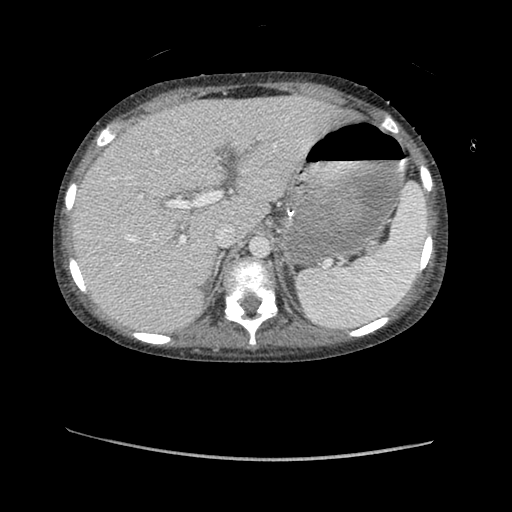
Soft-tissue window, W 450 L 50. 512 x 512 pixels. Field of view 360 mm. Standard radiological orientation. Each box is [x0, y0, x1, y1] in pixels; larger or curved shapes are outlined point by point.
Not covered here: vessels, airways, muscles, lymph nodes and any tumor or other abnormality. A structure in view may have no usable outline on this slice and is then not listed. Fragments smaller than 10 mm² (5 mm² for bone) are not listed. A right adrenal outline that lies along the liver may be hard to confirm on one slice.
Axial CT image, boy aged 12.
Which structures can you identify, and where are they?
[{"structure": "liver", "location": ["outline 284,95 306,96 337,104 368,119 332,126 309,144 282,195 270,206 259,224 230,248 221,247 217,251 202,287 201,310 193,320 174,331 156,333 132,328 111,316 88,287 72,238 76,196 92,163 122,132 160,110 208,99"], "area": "area 190.1 cm²"},
{"structure": "right adrenal", "location": ["outline 222,250 225,250 225,252 218,267 213,283 211,287 207,289 207,285"]},
{"structure": "vertebral canal", "location": ["[241, 297, 259, 312]"]},
{"structure": "stomach", "location": ["outline 360,121 373,122 391,133 405,150 405,168 391,216 378,237 357,253 315,265 291,265 282,255 278,237 281,201 311,146 328,131"], "area": "area 67.3 cm²"},
{"structure": "spleen", "location": ["outline 411,180 420,186 423,194 426,230 417,268 405,293 387,311 360,325 329,328 312,321 303,311 296,293 297,275 316,266 347,264 379,248 388,238 403,188"], "area": "area 44.7 cm²"},
{"structure": "bone", "location": ["[65, 184, 76, 209]", "outline 72,260 74,260 77,263 80,269 85,286 84,290 80,289 72,276 69,267 70,262", "[97, 129, 114, 145]", "[134, 332, 169, 344]", "outline 254,262 262,269 260,273 264,279 261,280 259,284 263,285 266,290 272,292 276,310 270,317 264,319 257,327 254,332 255,343 251,344 251,336 248,330 240,323 228,319 225,310 226,298 235,291 234,288 237,285 241,285 242,279 239,276 237,278 235,274 240,274 241,272 238,270 245,268 249,264 252,265 with a hole 246,287 250,288 262,299 257,310 261,315 253,320 241,318 244,311 236,301 242,296 242,291", "[240, 262, 246, 265]", "outline 380,318 387,318 387,320 383,325 373,331 358,336 350,334 352,331", "[382, 117, 397, 132]", "outline 428,237 431,239 432,242 432,250 425,266 419,269 419,263 422,256 424,243", "[420, 167, 432, 190]"]},
{"structure": "body surface (skin)", "location": ["outline 272,71 314,72 359,84 389,103 423,141 439,171 447,207 445,270 430,306 408,328 380,343 309,361 252,363 176,359 125,347 86,326 69,308 60,291 52,255 52,229 62,179 87,133 118,102 153,84 204,74"]}]